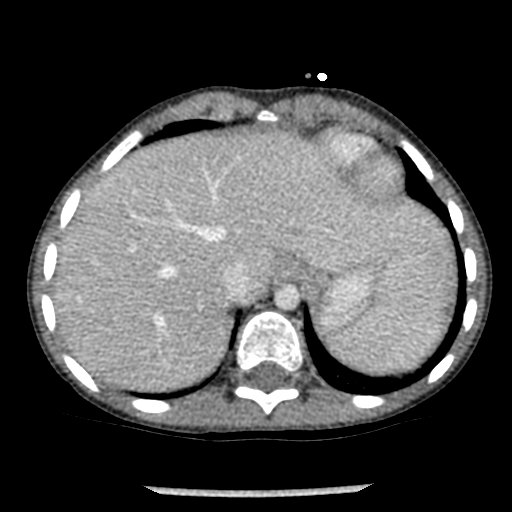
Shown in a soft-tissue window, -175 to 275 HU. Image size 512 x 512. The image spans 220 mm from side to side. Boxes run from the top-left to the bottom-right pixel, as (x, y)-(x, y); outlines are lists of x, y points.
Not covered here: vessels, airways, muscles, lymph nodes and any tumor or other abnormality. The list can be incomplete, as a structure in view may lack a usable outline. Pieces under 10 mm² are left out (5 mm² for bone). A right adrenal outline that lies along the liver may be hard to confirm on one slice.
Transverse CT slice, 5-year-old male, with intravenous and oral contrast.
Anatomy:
| Structure | Location |
|---|---|
| Spinal canal | outline (267, 364) (273, 364) (277, 366) (286, 374) (284, 382) (280, 386) (273, 389) (264, 389) (254, 380) (254, 375) (257, 370) (261, 366) |
| Right lung | outline (190, 119) (209, 120) (215, 122) (218, 125) (217, 127) (210, 130) (191, 133) (187, 135) (162, 139) (155, 138) (156, 135) (168, 124) |
| Left lung | outline (307, 319) (325, 350) (337, 362) (349, 370) (369, 378) (380, 380) (400, 381) (412, 377) (405, 383) (401, 383) (392, 389) (378, 393) (355, 393) (333, 386) (320, 374) (313, 361) (305, 331); outline (403, 157) (407, 157) (415, 165) (425, 181) (445, 207) (449, 217) (449, 225) (447, 225) (432, 209) (411, 195) (407, 188) (406, 171); outline (460, 271) (463, 280) (463, 306) (460, 313) (459, 324) (455, 335) (448, 348) (439, 360) (427, 371) (418, 375) (418, 371) (436, 352) (450, 329) (450, 326) (456, 313) (458, 296) (460, 292) |
| Heart | outline (328, 128) (360, 133) (373, 139) (399, 163) (402, 172) (400, 191) (390, 198) (375, 200) (349, 184) (312, 143) (316, 136) |
| Esophagus | outline (281, 255) (291, 256) (303, 265) (305, 274) (302, 279) (298, 281) (286, 281) (282, 283) (275, 283) (272, 280) (271, 265) (273, 261) (278, 256) |
| Liver | outline (236, 130) (271, 130) (297, 136) (359, 197) (371, 203) (400, 198) (411, 200) (439, 221) (447, 240) (442, 246) (422, 252) (384, 257) (337, 271) (314, 265) (294, 251) (273, 252) (262, 289) (253, 298) (238, 300) (231, 305) (225, 348) (204, 375) (185, 385) (167, 389) (138, 389) (102, 379) (73, 353) (60, 324) (56, 282) (60, 249) (66, 233) (98, 181) (135, 153) (169, 140) |
| Spleen | outline (445, 247) (452, 249) (454, 258) (451, 313) (441, 335) (419, 361) (398, 371) (371, 373) (343, 360) (328, 347) (330, 334) (346, 329) (369, 308) (390, 261) (420, 256) |
| Stomach | outline (365, 266) (375, 266) (378, 269) (364, 307) (356, 316) (343, 325) (332, 330) (325, 330) (318, 322) (316, 314) (316, 306) (324, 288) (337, 276) |
| Bones | (42, 295)-(55, 330); (43, 243)-(57, 280); (60, 190)-(79, 228); (64, 356)-(97, 391); outline (136, 131) (141, 136) (136, 143) (111, 167) (106, 170) (102, 170) (103, 164) (111, 152) (128, 136); (132, 399)-(168, 413); outline (240, 386) (257, 389) (265, 394) (269, 394) (278, 389) (295, 389) (298, 392) (298, 394) (294, 398) (283, 399) (279, 401) (268, 413) (266, 413) (255, 400) (240, 397) (235, 392); outline (263, 312) (275, 312) (284, 317) (293, 327) (301, 355) (300, 362) (294, 361) (292, 363) (294, 369) (289, 370) (271, 359) (264, 359) (247, 369) (243, 369) (240, 366) (238, 350) (243, 331) (252, 318); (258, 111)-(276, 121); (353, 396)-(382, 408); outline (403, 141) (411, 145) (426, 161) (432, 171) (433, 177) (431, 179) (429, 179) (419, 169) (416, 163) (405, 150) (402, 143); (429, 354)-(453, 382); (448, 200)-(463, 232); (463, 299)-(477, 330); (464, 248)-(476, 281) |
| Skin surface | outline (314, 83) (354, 92) (392, 113) (436, 157) (471, 207) (489, 253) (491, 293) (483, 328) (466, 361) (445, 385) (413, 407) (373, 423) (327, 431) (176, 433) (120, 419) (87, 401) (60, 376) (46, 357) (28, 308) (30, 255) (40, 226) (60, 190) (118, 130) (164, 100) (211, 86) (275, 88) |